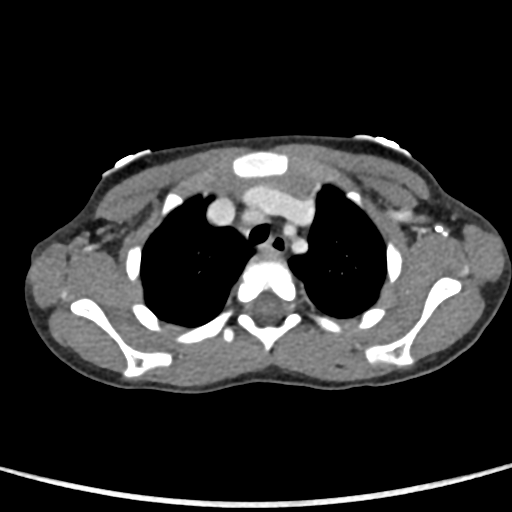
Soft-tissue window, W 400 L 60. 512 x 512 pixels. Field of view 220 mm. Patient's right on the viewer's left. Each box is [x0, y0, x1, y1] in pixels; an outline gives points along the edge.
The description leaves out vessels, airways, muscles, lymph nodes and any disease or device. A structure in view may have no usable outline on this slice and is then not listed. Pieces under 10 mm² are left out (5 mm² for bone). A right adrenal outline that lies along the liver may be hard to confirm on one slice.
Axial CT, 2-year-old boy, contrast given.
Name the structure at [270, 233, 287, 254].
Esophagus.
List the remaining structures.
Right lung: outline 196,196 209,200 204,216 210,226 229,228 247,242 253,229 265,225 267,236 251,246 252,253 230,286 218,313 204,323 189,326 162,319 148,306 141,266 142,252 152,234 174,210
Thymus: outline 255,179 297,180 307,186 310,189 310,192 307,197 303,200 300,200 281,191 263,185 253,186 248,189 244,188 244,184 247,181
Spinal canal: [256, 295, 281, 322]
Left lung: outline 326,186 337,190 364,214 379,235 385,251 385,272 375,299 347,317 322,310 311,299 303,279 290,266 293,258 301,258 310,248 309,237 319,194
Bones: outline 80,299 89,299 96,304 109,324 126,345 142,353 168,354 171,358 170,363 168,365 150,367 138,375 127,376 124,372 128,367 128,362 119,344 93,320 82,315 78,315 72,311 71,305; [126, 247, 140, 279]; [133, 304, 159, 330]; [163, 194, 181, 213]; outline 228,312 230,313 229,315 223,323 220,330 215,335 206,337 199,341 188,343 178,340 178,338 182,335 199,328 211,322 222,314; [233, 152, 287, 176]; [238, 262, 295, 302]; outline 242,314 248,316 252,320 254,325 259,329 263,329 266,327 279,328 284,324 286,318 291,314 298,315 300,319 298,322 279,336 268,349 266,349 264,343 238,321 238,318; [319, 318, 339, 331]; [359, 308, 384, 328]; outline 442,278 450,278 458,281 460,283 460,289 457,293 442,300 416,333 409,346 409,355 412,359 411,363 397,364 382,360 371,362 366,356 366,351 374,346 391,344 404,337 421,318 430,290 436,282; [387, 244, 401, 281]
Skin surface: outline 286,134 366,135 389,140 412,155 449,193 495,228 510,246 510,295 469,348 434,371 387,385 328,390 256,383 199,393 108,385 74,370 50,350 36,331 26,305 25,282 32,254 47,236 80,210 112,166 127,156 147,150